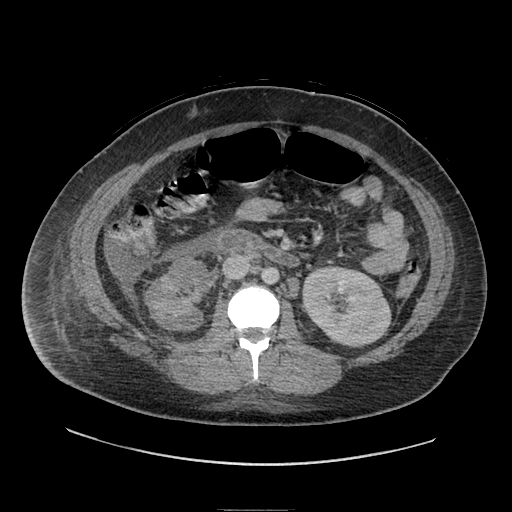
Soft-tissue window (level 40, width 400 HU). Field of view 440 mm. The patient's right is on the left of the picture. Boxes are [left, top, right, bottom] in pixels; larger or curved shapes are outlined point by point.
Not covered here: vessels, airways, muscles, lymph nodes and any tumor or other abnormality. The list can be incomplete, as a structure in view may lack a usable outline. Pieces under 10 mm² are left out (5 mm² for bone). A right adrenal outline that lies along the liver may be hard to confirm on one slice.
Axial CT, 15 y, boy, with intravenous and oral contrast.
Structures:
| Organ or tissue | Where |
|---|---|
| Large intestine | outline 266,125 289,131 306,130 338,142 367,158 365,170 357,181 342,187 286,170 278,171 258,187 228,187 189,215 156,220 153,227 158,244 146,254 135,253 124,240 105,233 106,226 129,202 170,174 201,142; [395, 257, 421, 298] |
| Right kidney | outline 183,257 192,257 204,265 208,272 209,288 195,301 195,305 203,314 202,324 192,331 171,331 159,326 153,320 144,299 144,292 153,282 165,275 176,260 |
| Duodenum | outline 226,229 247,230 271,246 297,256 300,262 294,267 288,267 250,250 239,250 230,253 222,251 218,247 217,237 222,230 |
| Small intestine | [235, 197, 284, 222]; outline 367,175 375,175 382,180 382,194 387,205 391,209 399,211 405,218 404,236 408,241 407,254 399,270 384,275 368,273 361,263 364,257 381,249 368,244 365,231 369,222 381,223 383,221 380,206 374,199 366,197 361,206 357,208 344,200 338,193 342,188 362,185 362,179 |
| Spinal canal | [245, 327, 262, 341] |
| Left kidney | outline 325,267 356,270 376,282 391,315 389,326 380,337 362,346 344,345 332,338 309,316 302,297 304,281 309,273 |
| Bones | [228, 287, 279, 330]; outline 242,337 252,343 257,343 266,337 269,338 268,346 262,350 257,357 258,374 256,378 254,378 253,375 253,364 251,354 248,350 242,348 239,344 239,339 |
| Skin surface | outline 253,84 345,96 383,112 431,151 463,197 475,223 485,260 487,296 483,318 465,354 432,391 417,401 378,415 322,425 210,425 145,415 89,395 56,378 36,355 22,317 24,267 44,216 70,178 119,133 150,112 208,90 |